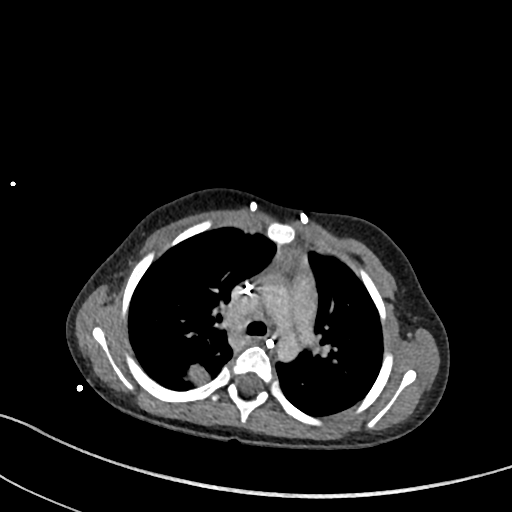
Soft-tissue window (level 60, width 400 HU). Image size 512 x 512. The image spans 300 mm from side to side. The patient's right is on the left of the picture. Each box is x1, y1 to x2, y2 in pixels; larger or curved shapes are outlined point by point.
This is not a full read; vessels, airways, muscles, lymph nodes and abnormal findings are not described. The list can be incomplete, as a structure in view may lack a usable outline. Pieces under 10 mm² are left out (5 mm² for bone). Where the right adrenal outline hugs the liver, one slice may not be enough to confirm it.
CT, axial slice, male aged 3, contrast given.
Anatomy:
Right lung at outline [221, 228, 232, 228, 250, 236, 258, 234, 272, 243, 274, 251, 262, 269, 238, 281, 230, 289, 228, 299, 220, 296, 219, 287, 207, 286, 217, 295, 217, 303, 209, 312, 212, 323, 208, 327, 216, 333, 224, 333, 231, 356, 216, 372, 209, 371, 199, 361, 190, 363, 180, 376, 186, 387, 173, 389, 157, 381, 142, 366, 130, 342, 130, 303, 147, 270, 171, 248, 193, 236] with a hole [189, 331, 198, 334, 189, 339, 182, 335]. Vertebral canal: outline [244, 373, 253, 373, 257, 375, 262, 381, 261, 391, 251, 398, 243, 397, 238, 392, 236, 386, 238, 378]. The esophagus is at outline [268, 334, 275, 334, 277, 336, 277, 352, 274, 356, 269, 355, 259, 345, 253, 345, 248, 347, 245, 347, 243, 345, 244, 341, 248, 336, 263, 337]. The thymus is at outline [283, 243, 293, 244, 302, 249, 303, 251, 301, 258, 299, 263, 295, 267, 282, 268, 277, 266, 273, 262, 278, 245]. The left lung is at outline [313, 253, 332, 258, 353, 273, 369, 295, 381, 327, 381, 362, 371, 386, 348, 407, 326, 415, 311, 415, 297, 407, 284, 394, 276, 369, 278, 363, 292, 364, 303, 352, 312, 358, 328, 359, 333, 366, 338, 364, 334, 355, 339, 348, 329, 341, 324, 342, 323, 333, 316, 329, 320, 294, 310, 264] with a hole [332, 294, 336, 304, 328, 324, 335, 327, 326, 331, 323, 324]. The bone is at outline [96, 328, 100, 329, 103, 333, 105, 343, 111, 359, 123, 377, 129, 383, 129, 386, 120, 378, 110, 362, 106, 354, 106, 351, 94, 337, 93, 331]; outline [149, 255, 151, 255, 152, 257, 151, 261, 135, 285, 127, 303, 127, 306, 124, 309, 124, 291, 128, 280, 136, 266]; outline [130, 359, 155, 383, 163, 388, 175, 392, 185, 392, 203, 386, 214, 380, 224, 369, 229, 372, 229, 378, 226, 383, 216, 388, 210, 394, 203, 398, 190, 401, 165, 401, 151, 394, 138, 382, 130, 370, 128, 364, 128, 360]; outline [205, 222, 209, 225, 207, 228, 186, 237, 180, 241, 175, 242, 176, 238, 180, 234, 194, 226]; x1=212 y1=395 x2=218 y2=401; outline [231, 385, 235, 387, 237, 396, 244, 402, 253, 401, 262, 392, 266, 394, 266, 398, 264, 401, 257, 405, 243, 421, 241, 411, 229, 393, 228, 389]; outline [253, 347, 260, 348, 268, 359, 271, 376, 267, 381, 253, 371, 237, 373, 234, 370, 238, 358, 246, 350]; outline [272, 224, 288, 226, 293, 231, 293, 236, 288, 241, 279, 243, 271, 238, 268, 234, 268, 229]; outline [274, 384, 276, 384, 280, 393, 290, 404, 307, 416, 314, 420, 317, 420, 319, 424, 318, 425, 303, 422, 288, 413, 272, 391, 272, 387]; outline [388, 356, 391, 358, 391, 368, 387, 380, 377, 397, 367, 407, 361, 410, 360, 407, 372, 388, 382, 368, 382, 365]; outline [362, 273, 365, 273, 371, 280, 381, 298, 385, 309, 385, 314, 383, 316, 380, 314, 376, 304, 364, 283]; outline [409, 370, 412, 370, 415, 373, 415, 378, 398, 393, 393, 403, 372, 425, 370, 425, 371, 421, 392, 400, 400, 387, 404, 375]. Body surface (skin) at outline [210, 188, 241, 190, 292, 208, 361, 218, 378, 227, 397, 245, 439, 317, 449, 347, 445, 388, 424, 421, 395, 440, 370, 447, 264, 447, 198, 437, 142, 421, 117, 410, 85, 383, 66, 338, 68, 314, 81, 289, 149, 213, 186, 194].